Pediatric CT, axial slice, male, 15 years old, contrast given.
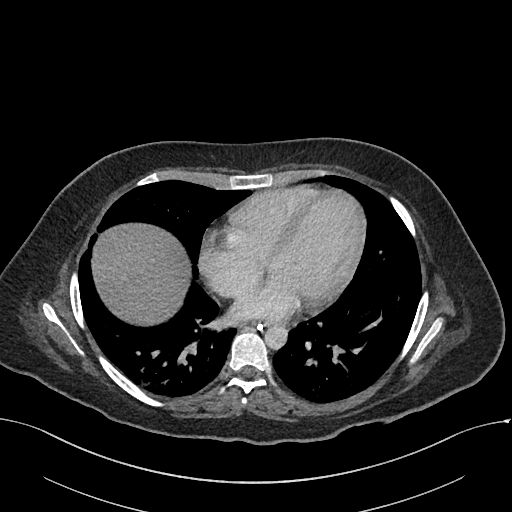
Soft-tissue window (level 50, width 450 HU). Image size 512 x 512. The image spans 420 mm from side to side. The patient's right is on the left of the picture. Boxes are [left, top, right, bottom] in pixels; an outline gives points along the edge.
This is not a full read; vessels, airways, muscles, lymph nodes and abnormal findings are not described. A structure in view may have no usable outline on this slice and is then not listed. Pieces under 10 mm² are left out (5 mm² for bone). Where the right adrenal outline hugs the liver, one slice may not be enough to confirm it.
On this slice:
- Right lung: outline 87,250 91,255 91,279 101,303 125,324 136,328 165,324 182,309 193,282 217,305 217,314 210,321 203,323 200,317 193,318 197,325 193,331 199,332 200,336 205,331 217,334 233,331 225,360 210,381 192,393 170,393 156,389 143,377 136,382 106,355 86,322 80,298 78,270 80,259 with a hole 197,337 200,338 198,352 187,358 192,367 190,372 186,366 177,366 175,360 183,347 with a hole 154,349 161,351 153,360 149,352 with a hole 164,360 168,364 163,368 161,364; outline 166,180 180,180 213,190 246,190 249,193 215,217 205,228 194,264 195,272 186,247 165,227 146,221 123,221 101,230 98,228 110,207 127,192; area 96.5 cm²
- Liver: outline 132,223 152,225 172,235 182,246 190,264 190,279 181,304 173,314 155,325 139,325 117,316 101,298 94,280 91,258 101,234 114,226; area 54.1 cm²
- Heart: outline 308,183 323,183 344,190 363,209 365,238 350,280 329,306 289,328 264,318 236,325 227,323 200,274 199,255 206,230 228,210 259,191; area 124.9 cm²
- Vertebral canal: [242, 365, 254, 378]
- Esophagus: [250, 319, 268, 338]; area 1.6 cm²
- Left lung: outline 327,176 339,176 363,184 378,192 391,205 413,239 419,260 421,294 399,352 371,384 341,399 313,401 284,382 274,368 273,358 287,343 292,330 302,322 307,324 330,307 351,282 364,251 368,224 360,201 345,189 324,181 with a hole 380,314 383,319 377,326 360,331 with a hole 318,320 323,323 321,328 315,323 with a hole 307,339 312,342 308,352 303,347 with a hole 327,343 336,343 345,349 346,352 339,357 346,371 341,365 332,363 331,349 325,346 with a hole 361,345 364,348 357,355 349,350 with a hole 309,357 318,361 317,367 304,365; area 104.5 cm²
- Bone: outline 44,304 47,304 52,308 56,317 82,353 76,348 72,341 66,335 65,331 54,321 51,321 47,318 43,309; outline 74,275 76,277 79,292 83,326 81,326 75,318 70,300 70,283; outline 101,357 147,397 158,402 160,405 151,405 146,403 121,387 104,369 100,361; [138, 174, 157, 184]; outline 233,378 237,378 247,382 253,382 263,379 265,380 265,384 256,385 246,393 243,388 237,384 228,385; [229, 174, 271, 188]; [230, 334, 268, 370]; outline 391,198 399,202 408,213 413,224 413,234 395,209; outline 425,293 427,293 428,303 421,327 413,343 403,356 402,353 404,346 416,316 418,305; outline 438,319 441,323 439,329 425,345 416,359 411,361 420,342 432,327 432,325
- Body surface (skin): outline 324,137 358,140 402,156 422,170 447,199 491,277 505,322 501,350 491,368 476,383 434,405 386,423 356,425 320,441 255,445 168,437 143,431 113,421 28,375 1,366 1,270 58,193 83,170 119,150 165,140 251,144